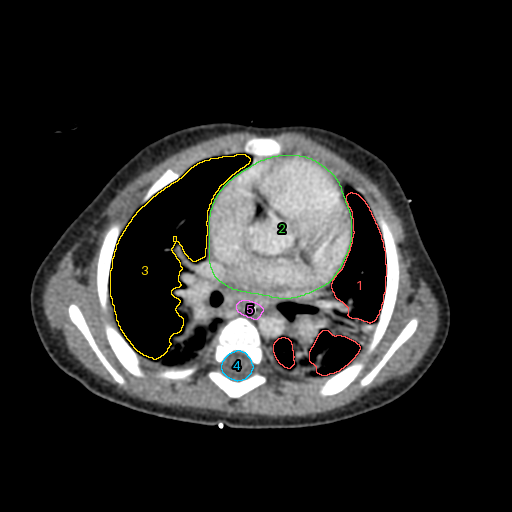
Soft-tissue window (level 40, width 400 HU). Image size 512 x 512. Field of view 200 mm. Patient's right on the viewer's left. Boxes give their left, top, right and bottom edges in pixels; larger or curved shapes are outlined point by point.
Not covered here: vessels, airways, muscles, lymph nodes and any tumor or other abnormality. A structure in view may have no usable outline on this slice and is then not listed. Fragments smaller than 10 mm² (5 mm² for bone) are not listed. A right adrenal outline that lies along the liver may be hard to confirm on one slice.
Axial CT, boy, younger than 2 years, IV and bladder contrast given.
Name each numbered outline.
1: left lung
2: heart
3: right lung
4: spinal canal
5: esophagus
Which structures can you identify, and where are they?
The spinal canal is at left=221, top=350, right=253, bottom=381. Right lung at outline (236, 154) (245, 154) (250, 161) (222, 184) (211, 200) (207, 211) (205, 256) (192, 261) (177, 241) (171, 249) (182, 267) (178, 276) (181, 285) (171, 291) (180, 300) (175, 309) (183, 318) (181, 330) (170, 337) (171, 344) (160, 357) (153, 359) (143, 355) (120, 329) (110, 296) (110, 270) (116, 244) (136, 212) (191, 167) (210, 158). Left lung at left=273, top=337, right=294, bottom=368; left=309, top=330, right=360, bottom=375; outline (350, 192) (358, 194) (369, 207) (385, 250) (383, 302) (376, 319) (370, 323) (349, 317) (348, 308) (335, 297) (331, 288) (332, 280) (344, 264) (354, 232) (352, 212) (346, 201) (346, 195). Heart at outline (278, 155) (305, 156) (330, 171) (341, 186) (351, 216) (349, 249) (336, 274) (325, 285) (291, 298) (232, 289) (214, 276) (209, 263) (209, 216) (217, 194) (241, 171) (260, 160). Esophagus at left=236, top=300, right=263, bottom=319. Skeleton: outline (72, 304) (76, 306) (81, 312) (89, 332) (101, 354) (123, 379) (121, 383) (117, 381) (106, 368) (85, 336) (70, 318) (69, 307); outline (113, 228) (117, 228) (118, 232) (109, 264) (109, 271) (106, 283) (107, 288) (105, 305) (103, 306) (98, 295) (98, 261) (105, 237); outline (108, 327) (112, 328) (135, 354) (137, 359) (137, 367) (141, 374) (140, 375) (135, 375) (130, 372) (118, 359) (107, 338) (106, 329); outline (168, 170) (171, 170) (175, 174) (177, 174) (177, 177) (147, 197) (148, 192) (153, 185); left=164, top=370, right=191, bottom=378; outline (212, 372) (217, 372) (233, 382) (241, 382) (255, 375) (261, 376) (265, 380) (246, 393) (238, 397) (231, 397) (212, 380) (209, 376); left=216, top=318, right=261, bottom=363; left=246, top=138, right=280, bottom=156; left=321, top=364, right=361, bottom=395; outline (413, 319) (417, 322) (417, 324) (412, 334) (395, 350) (372, 380) (369, 383) (362, 385) (361, 381) (382, 360) (392, 344); outline (382, 222) (388, 227) (393, 238) (399, 272) (398, 286) (395, 295) (395, 302) (387, 326) (378, 342) (371, 349) (370, 347) (374, 338) (374, 334) (380, 321) (384, 299) (386, 296) (387, 285) (388, 259) (386, 252) (386, 243) (384, 240) (384, 233) (382, 229). The outer skin contour is at outline (214, 123) (328, 130) (367, 149) (392, 172) (406, 196) (420, 238) (445, 291) (448, 306) (448, 327) (436, 357) (403, 394) (373, 410) (325, 424) (291, 428) (214, 426) (164, 418) (112, 402) (72, 378) (49, 355) (35, 325) (31, 298) (35, 276) (51, 248) (134, 155) (162, 137).